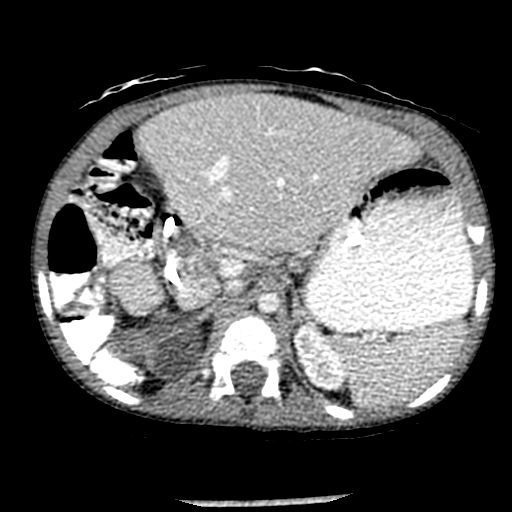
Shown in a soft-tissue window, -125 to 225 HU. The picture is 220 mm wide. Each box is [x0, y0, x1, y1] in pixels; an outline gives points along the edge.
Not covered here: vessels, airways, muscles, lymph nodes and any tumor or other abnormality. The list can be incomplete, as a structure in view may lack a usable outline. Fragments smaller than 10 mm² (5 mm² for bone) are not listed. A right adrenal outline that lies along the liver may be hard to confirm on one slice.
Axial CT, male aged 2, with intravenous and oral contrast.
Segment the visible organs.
Large intestine: outline 126,126 133,129 139,156 139,166 129,179 153,199 157,209 155,237 158,258 153,262 124,265 105,275 107,289 119,312 119,321 108,332 103,346 113,358 139,368 143,376 136,385 120,387 89,370 66,341 50,293 45,244 48,224 71,186 100,149
Right kidney: outline 166,310 176,310 193,316 201,323 204,334 204,348 198,365 185,377 173,381 160,379 140,365 116,357 106,345 109,335 116,327 143,327 158,313
Small intestine: [108, 264, 166, 317]
Liver: outline 239,93 298,98 394,128 419,144 420,155 369,180 345,206 332,227 310,247 297,253 289,256 261,255 211,242 188,227 140,152 135,134 144,121 171,107
Duodenum: outline 164,210 170,210 176,213 184,222 176,244 181,276 197,290 206,295 208,301 202,307 189,310 181,309 172,298 165,282 158,243 159,216
Spinal canal: [231, 361, 268, 397]
Left adrenal gland: [291, 286, 307, 331]
Left kidney: [293, 323, 346, 390]
Stomach: outline 409,164 438,168 455,184 476,269 476,289 471,308 459,318 392,334 339,333 316,324 307,316 301,300 302,284 308,269 326,248 346,209 364,187 381,174
Spleen: outline 461,319 469,321 469,328 452,367 414,398 394,409 373,412 355,409 346,367 326,336 382,344 409,332
Skeleton: [38, 273, 51, 316]; [104, 386, 138, 403]; outline 250,316 262,320 275,337 275,349 279,364 276,368 279,394 277,397 263,395 262,388 268,377 268,368 255,359 243,359 234,363 229,371 233,393 224,393 215,399 210,396 216,378 212,363 213,358 221,351 222,340 230,325; [326, 405, 352, 419]; outline 446,375 449,376 449,379 440,391 428,400 418,405 410,405 428,388; [467, 226, 483, 243]; [475, 279, 486, 315]
Outer skin contour: outline 214,78 286,80 404,104 439,120 464,147 479,179 491,221 495,252 494,294 489,320 475,357 453,389 433,407 391,424 344,432 266,432 178,425 139,417 100,401 79,386 54,356 40,326 31,283 36,222 52,174 86,130 114,106 177,82